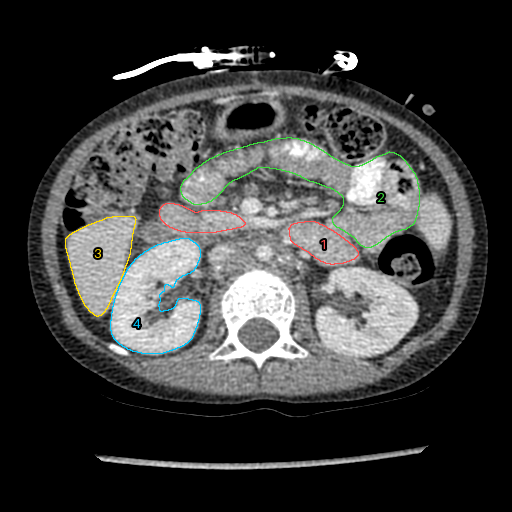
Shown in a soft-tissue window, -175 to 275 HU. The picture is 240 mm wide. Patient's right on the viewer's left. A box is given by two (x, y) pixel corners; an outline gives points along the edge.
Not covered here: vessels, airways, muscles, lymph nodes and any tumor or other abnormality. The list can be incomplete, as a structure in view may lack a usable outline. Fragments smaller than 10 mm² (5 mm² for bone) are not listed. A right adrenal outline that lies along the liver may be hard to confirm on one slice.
Pediatric CT, axial slice, girl aged 5, IV and oral contrast given.
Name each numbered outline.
1: duodenum
2: small intestine
3: liver
4: right kidney
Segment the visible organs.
Spinal canal: (242, 319)-(275, 349)
Liver: outline (112, 216) (134, 216) (136, 219) (130, 254) (121, 279) (105, 311) (96, 316) (84, 305) (74, 283) (65, 238) (88, 224)
Gallbladder: (144, 222)-(167, 243)
Spleen: (417, 193)-(451, 249)
Stomach: (215, 98)-(284, 141)
Duodenum: (159, 203)-(245, 232); (288, 221)-(358, 264)
Small intestine: outline (286, 137) (309, 142) (351, 166) (361, 165) (389, 151) (400, 155) (417, 178) (419, 206) (414, 223) (371, 247) (364, 247) (332, 222) (332, 217) (343, 204) (340, 194) (294, 173) (268, 167) (258, 167) (233, 180) (206, 203) (193, 204) (182, 196) (180, 186) (183, 180) (209, 158) (249, 144)
Large intestine: outline (187, 108) (198, 113) (211, 132) (206, 146) (187, 171) (151, 185) (134, 211) (102, 215) (71, 229) (63, 227) (61, 201) (74, 170) (92, 150) (131, 120); outline (308, 105) (351, 106) (377, 118) (381, 122) (384, 132) (381, 145) (368, 158) (353, 164) (345, 163) (331, 143) (308, 136) (300, 128) (296, 113) (300, 108); outline (396, 232) (414, 234) (424, 240) (429, 246) (434, 259) (434, 276) (427, 285) (418, 287) (406, 285) (387, 277) (376, 267) (378, 250) (385, 240)
Right kidney: outline (179, 238) (195, 242) (199, 246) (200, 257) (193, 271) (177, 279) (173, 287) (164, 286) (158, 305) (162, 311) (172, 308) (178, 298) (198, 301) (200, 314) (193, 336) (184, 345) (163, 353) (127, 349) (113, 338) (110, 330) (118, 286) (127, 268) (140, 254) (157, 244)
Left kidney: outline (340, 267) (367, 268) (402, 287) (415, 300) (417, 313) (411, 329) (388, 351) (371, 356) (350, 355) (322, 341) (316, 324) (316, 311) (320, 306) (331, 306) (354, 319) (363, 305) (360, 297) (347, 296) (330, 285) (328, 273)
Bones: (110, 344)-(127, 354); (191, 51)-(222, 67); outline (253, 272) (264, 272) (278, 277) (291, 292) (295, 307) (288, 333) (297, 345) (309, 353) (305, 359) (271, 355) (259, 366) (250, 356) (227, 360) (210, 359) (210, 355) (224, 343) (229, 334) (221, 310) (223, 295) (240, 277) with a hole (254, 316) (268, 319) (280, 331) (279, 339) (260, 354) (254, 354) (244, 347) (236, 334) (239, 328)
Skin surface: outline (205, 51) (248, 66) (340, 72) (418, 113) (463, 161) (475, 182) (485, 213) (485, 284) (479, 310) (469, 331) (456, 349) (428, 375) (402, 389) (356, 401) (235, 405) (178, 403) (140, 395) (110, 383) (76, 361) (54, 337) (38, 308) (28, 267) (28, 222) (42, 177) (62, 147) (88, 122) (130, 96) (178, 76) (196, 54)